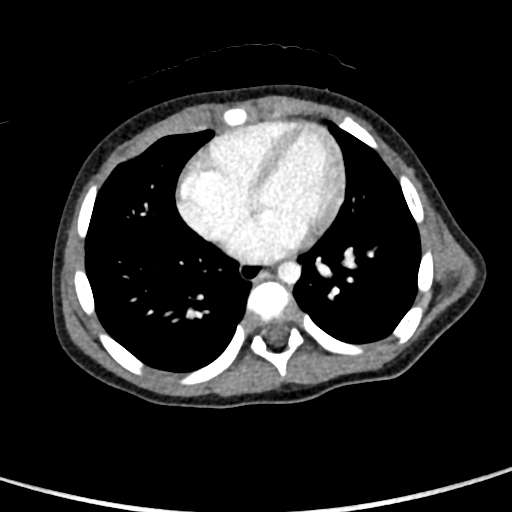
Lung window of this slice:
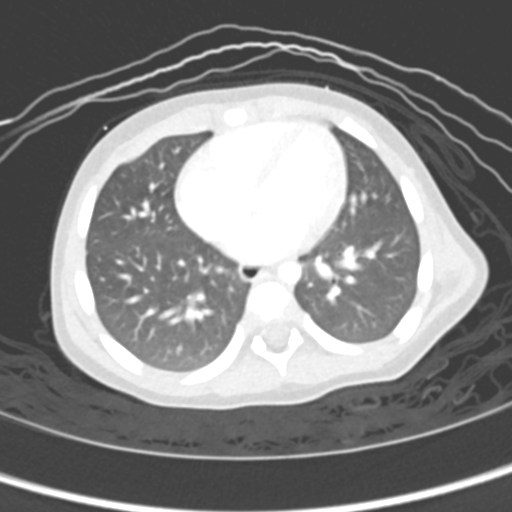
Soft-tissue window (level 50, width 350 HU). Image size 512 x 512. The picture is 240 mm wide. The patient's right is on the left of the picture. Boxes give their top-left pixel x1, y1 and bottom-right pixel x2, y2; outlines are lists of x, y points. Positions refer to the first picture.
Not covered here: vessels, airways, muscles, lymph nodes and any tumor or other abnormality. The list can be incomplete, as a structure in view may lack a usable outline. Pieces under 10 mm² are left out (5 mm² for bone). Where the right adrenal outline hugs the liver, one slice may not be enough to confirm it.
Transverse CT slice, 2 y, boy, with contrast.
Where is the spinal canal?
At x1=265 y1=324 x2=287 y2=347.
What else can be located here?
Right lung: outline [205, 130, 211, 131, 212, 136, 191, 155, 177, 177, 175, 207, 190, 229, 237, 263, 239, 275, 250, 287, 243, 314, 225, 348, 205, 365, 188, 371, 172, 371, 145, 363, 103, 326, 86, 273, 86, 236, 98, 193, 118, 165, 140, 155, 161, 138] with a hole [199, 292, 204, 298, 196, 301, 194, 306, 205, 313, 200, 319, 189, 321, 184, 317, 189, 298]
Left lung: outline [332, 126, 370, 148, 385, 165, 399, 186, 419, 238, 419, 264, 413, 300, 397, 324, 385, 336, 372, 341, 344, 341, 331, 335, 300, 306, 294, 295, 294, 287, 307, 266, 300, 258, 325, 237, 346, 201, 346, 160, 342, 147, 330, 130] with a hole [378, 242, 380, 246, 374, 258, 361, 254] with a hole [347, 245, 360, 252, 357, 261, 361, 267, 358, 270, 345, 270, 335, 265] with a hole [318, 254, 338, 274, 337, 280, 332, 283, 316, 273, 311, 263] with a hole [333, 282, 342, 291, 331, 303, 325, 295]
Heart: outline [277, 120, 312, 121, 326, 128, 343, 161, 343, 198, 328, 227, 304, 252, 274, 262, 243, 261, 220, 249, 184, 220, 176, 204, 178, 180, 188, 161, 212, 139, 232, 130]
Esophagus: x1=240 y1=264 x2=272 y2=279
Bones: outline [77, 272, 82, 272, 85, 275, 91, 290, 93, 308, 89, 313, 86, 312, 81, 306, 77, 296, 75, 288, 75, 275]; outline [92, 187, 95, 187, 93, 206, 87, 229, 85, 234, 82, 236, 80, 235, 77, 227, 79, 213, 84, 199]; outline [102, 335, 107, 336, 119, 344, 140, 362, 141, 365, 139, 368, 139, 373, 134, 373, 125, 368, 109, 353, 101, 340, 100, 337]; outline [238, 326, 240, 326, 243, 330, 243, 340, 232, 361, 223, 370, 209, 379, 196, 383, 184, 383, 183, 380, 212, 363, 225, 351, 232, 341]; x1=224 y1=109 x2=245 y2=125; outline [267, 282, 274, 282, 279, 284, 288, 295, 287, 302, 280, 312, 276, 316, 273, 315, 268, 319, 264, 319, 259, 313, 257, 313, 248, 306, 248, 302, 253, 290, 261, 284]; outline [293, 329, 295, 329, 298, 332, 302, 341, 295, 347, 287, 359, 285, 363, 285, 373, 282, 375, 272, 362, 255, 352, 251, 345, 254, 338, 256, 336, 259, 336, 265, 344, 265, 350, 267, 352, 273, 354, 281, 354, 290, 348, 288, 341, 291, 331]; outline [306, 315, 318, 328, 327, 335, 340, 342, 354, 346, 360, 351, 358, 353, 348, 354, 332, 351, 325, 348, 305, 328, 304, 317]; x1=340 y1=118 x2=375 y2=146; outline [413, 308, 419, 308, 421, 310, 421, 315, 418, 324, 413, 333, 405, 341, 401, 342, 400, 337, 396, 335, 394, 331, 405, 315]; outline [403, 177, 406, 178, 414, 187, 420, 200, 423, 216, 419, 221, 416, 220, 412, 214, 404, 196, 401, 185, 401, 179]; x1=418 y1=253 x2=432 y2=290
Skin surface: outline [264, 84, 299, 84, 336, 92, 370, 108, 401, 135, 483, 259, 485, 279, 477, 298, 402, 373, 388, 379, 339, 387, 305, 401, 219, 409, 178, 407, 147, 401, 97, 379, 77, 365, 62, 348, 52, 313, 52, 258, 56, 234, 66, 200, 82, 165, 115, 128, 151, 106, 198, 92]